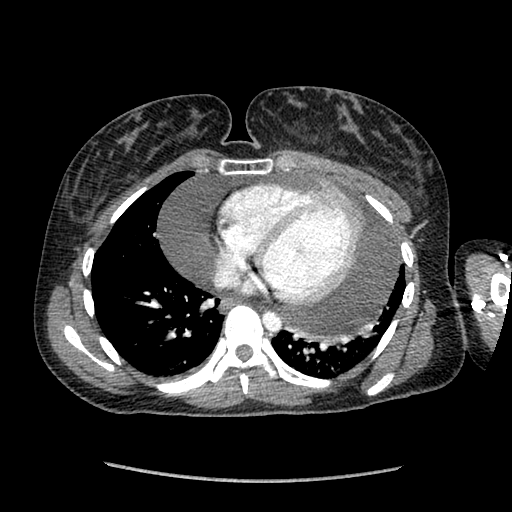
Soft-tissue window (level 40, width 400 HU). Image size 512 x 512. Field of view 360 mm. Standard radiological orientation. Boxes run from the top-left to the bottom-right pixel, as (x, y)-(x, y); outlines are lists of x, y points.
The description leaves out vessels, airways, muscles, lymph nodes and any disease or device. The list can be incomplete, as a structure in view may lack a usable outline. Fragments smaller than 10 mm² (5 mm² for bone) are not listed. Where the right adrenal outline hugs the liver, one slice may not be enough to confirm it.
Pediatric CT, axial slice, girl aged 16, with intravenous and oral contrast.
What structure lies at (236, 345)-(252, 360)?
Spinal canal.
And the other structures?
Right breast: outline (186, 94) (212, 94) (226, 103) (231, 127) (224, 140) (214, 147) (186, 151) (139, 180) (104, 208) (83, 240) (69, 243) (60, 239) (53, 228) (55, 202) (64, 175) (80, 148) (103, 126) (129, 110) (160, 98)
Right lung: outline (178, 172) (187, 172) (189, 176) (161, 202) (151, 235) (172, 269) (202, 292) (196, 316) (201, 318) (212, 309) (221, 319) (215, 344) (199, 362) (182, 358) (159, 371) (130, 362) (107, 337) (96, 315) (92, 266) (94, 256) (122, 214) (144, 193) with a hole (145, 289) (161, 302) (160, 309) (148, 310) (133, 303) (143, 297) (141, 293) with a hole (148, 319) (155, 320) (149, 328) (146, 327) with a hole (171, 325) (191, 329) (192, 336) (178, 337) (160, 347) (160, 339)
Heart: outline (280, 175) (312, 178) (333, 186) (349, 201) (357, 221) (359, 247) (351, 270) (332, 293) (307, 306) (269, 304) (234, 293) (220, 280) (208, 255) (207, 222) (219, 196) (242, 180)
Esophagus: (220, 298)-(237, 311)
Left breast: outline (286, 86) (353, 92) (386, 106) (405, 119) (427, 142) (443, 171) (446, 203) (442, 213) (437, 217) (418, 215) (386, 182) (347, 163) (300, 150) (263, 150) (247, 130) (248, 106) (264, 90)
Left lung: outline (401, 274) (405, 279) (405, 287) (400, 304) (391, 321) (368, 355) (347, 371) (332, 378) (308, 375) (285, 362) (274, 349) (272, 339) (283, 330) (289, 332) (295, 339) (301, 338) (307, 342) (317, 343) (322, 350) (330, 346) (345, 344) (357, 337) (369, 336)
Bones: outline (67, 325) (73, 328) (79, 336) (82, 345) (95, 358) (100, 361) (111, 364) (113, 366) (113, 370) (107, 370) (94, 361) (86, 353) (70, 343) (64, 334) (64, 328); (82, 248)-(93, 275); (83, 290)-(93, 315); outline (101, 337) (105, 338) (117, 353) (120, 361) (118, 364) (102, 348) (99, 341); outline (143, 187) (145, 188) (145, 190) (112, 222) (110, 220) (111, 217) (118, 207) (132, 194); outline (240, 305) (247, 306) (255, 313) (263, 331) (262, 337) (269, 341) (284, 363) (307, 376) (327, 380) (327, 385) (316, 388) (286, 381) (267, 355) (266, 364) (275, 372) (272, 376) (265, 369) (266, 364) (228, 366) (216, 382) (209, 379) (194, 389) (176, 394) (163, 392) (158, 387) (160, 384) (182, 380) (199, 371) (209, 361) (220, 339) (226, 338) (225, 323) (228, 314) with a hole (242, 344) (249, 345) (253, 352) (252, 356) (243, 363) (235, 354) (235, 349); (220, 159)-(269, 174); (240, 374)-(248, 393); outline (367, 195) (377, 200) (389, 211) (392, 216) (391, 221) (388, 221) (366, 199); outline (387, 374) (393, 375) (388, 384) (376, 393) (369, 394) (368, 390); outline (395, 320) (397, 321) (397, 323) (391, 339) (379, 354) (374, 357) (373, 355) (382, 336) (391, 323); (401, 242)-(413, 266); (402, 282)-(414, 307); (490, 273)-(510, 300)
Skin surface: outline (284, 86) (345, 90) (375, 100) (399, 114) (425, 139) (441, 166) (449, 198) (449, 237) (452, 243) (457, 246) (472, 240) (490, 239) (511, 245) (511, 295) (489, 357) (483, 363) (466, 363) (448, 383) (432, 391) (334, 413) (194, 417) (114, 413) (86, 402) (63, 385) (47, 367) (34, 334) (34, 294) (44, 236) (60, 182) (72, 159) (98, 130) (121, 114) (154, 100) (184, 94) (212, 93) (222, 98) (228, 105) (233, 133) (242, 136) (245, 115) (253, 99) (265, 90)